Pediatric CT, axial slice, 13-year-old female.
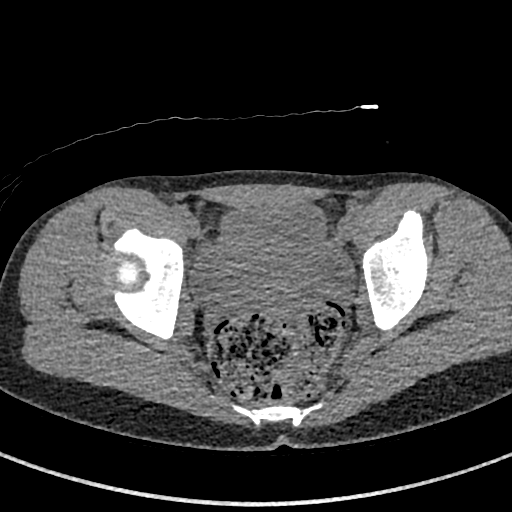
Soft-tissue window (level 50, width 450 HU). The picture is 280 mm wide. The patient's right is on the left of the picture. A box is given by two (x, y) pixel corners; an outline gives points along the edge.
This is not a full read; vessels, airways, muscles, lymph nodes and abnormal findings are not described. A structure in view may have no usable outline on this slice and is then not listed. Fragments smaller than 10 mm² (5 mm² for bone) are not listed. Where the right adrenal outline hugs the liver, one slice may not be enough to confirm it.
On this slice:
Right proximal femur: (113, 259)-(142, 286)
Gonad (ovary): (189, 251)-(235, 305)
Rectum: outline (241, 310) (270, 312) (293, 325) (306, 366) (327, 379) (318, 396) (303, 403) (247, 406) (218, 384) (206, 361) (205, 335) (219, 317)
Uterus and cervix: outline (222, 236) (243, 240) (274, 255) (294, 254) (327, 241) (337, 242) (355, 272) (352, 294) (323, 296) (296, 308) (222, 307) (237, 283) (234, 266) (208, 246) (210, 241)
Urinary bladder: outline (306, 203) (313, 204) (324, 214) (327, 227) (318, 241) (296, 251) (276, 251) (244, 237) (222, 233) (220, 230) (221, 217) (229, 208) (273, 210)
Large intestine: outline (325, 299) (339, 300) (348, 307) (351, 313) (351, 326) (347, 339) (333, 366) (328, 373) (323, 374) (314, 371) (304, 357) (299, 338) (299, 325) (305, 310) (315, 302)
Other bones: outline (134, 228) (146, 236) (171, 240) (182, 251) (183, 274) (177, 313) (172, 334) (165, 339) (133, 324) (115, 301) (116, 292) (139, 292) (150, 279) (142, 258) (114, 247) (126, 231); outline (318, 404) (321, 404) (321, 406) (312, 409) (301, 419) (297, 425) (294, 425) (292, 422) (293, 419) (291, 417) (276, 420) (261, 418) (259, 420) (259, 423) (257, 424) (249, 416) (237, 411) (234, 408) (234, 406) (238, 406) (250, 412) (253, 410) (260, 410) (263, 408) (274, 406) (289, 406) (295, 407) (302, 411); outline (408, 210) (419, 214) (422, 222) (422, 242) (427, 258) (424, 288) (413, 307) (396, 324) (389, 329) (382, 329) (374, 321) (363, 258) (375, 243) (396, 232)
Outer skin contour: outline (228, 170) (289, 170) (346, 175) (380, 172) (425, 174) (470, 192) (509, 216) (510, 397) (434, 425) (371, 441) (316, 449) (214, 451) (155, 443) (95, 429) (1, 394) (1, 268) (20, 237) (36, 219) (62, 202) (113, 180)